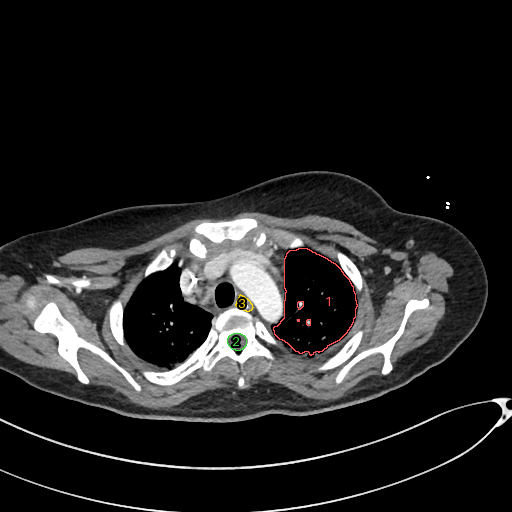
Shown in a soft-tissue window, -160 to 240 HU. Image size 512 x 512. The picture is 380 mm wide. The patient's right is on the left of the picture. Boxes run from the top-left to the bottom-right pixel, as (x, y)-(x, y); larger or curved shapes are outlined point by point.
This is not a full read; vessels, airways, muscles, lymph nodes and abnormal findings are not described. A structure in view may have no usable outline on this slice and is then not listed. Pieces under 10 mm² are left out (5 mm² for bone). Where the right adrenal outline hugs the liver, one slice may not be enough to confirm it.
CT, axial slice, 15-year-old girl, contrast given.
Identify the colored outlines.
1: left lung
2: spinal canal
3: esophagus
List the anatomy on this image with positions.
[{"structure": "spinal canal", "location": ["(227, 333)-(246, 350)"]},
{"structure": "right lung", "location": ["outline (172, 265) (179, 269) (179, 289) (183, 300) (209, 313) (211, 325) (198, 347) (184, 359) (167, 366) (152, 363) (133, 351) (124, 335) (124, 311) (143, 280)"]},
{"structure": "left lung", "location": ["outline (298, 248) (307, 248) (335, 263) (353, 286) (357, 304) (355, 317) (347, 332) (322, 351) (311, 355) (307, 351) (295, 351) (273, 330) (284, 317) (284, 258) (289, 250)"]},
{"structure": "esophagus", "location": ["(235, 294)-(253, 311)"]},
{"structure": "skeleton", "location": ["outline (49, 303) (54, 303) (56, 305) (62, 317) (73, 327) (80, 338) (106, 353) (119, 367) (127, 372) (139, 386) (139, 389) (136, 389) (114, 365) (99, 354) (80, 346) (76, 351) (76, 359) (80, 369) (88, 379) (87, 383) (82, 382) (78, 378) (75, 368) (58, 352) (58, 338) (51, 332) (42, 333) (34, 327) (35, 321)", "(110, 302)-(122, 344)", "outline (233, 308) (248, 314) (251, 317) (250, 319) (242, 315) (231, 315) (221, 330) (227, 331) (237, 327) (245, 327) (250, 322) (255, 328) (256, 322) (260, 322) (272, 337) (274, 343) (262, 338) (257, 333) (254, 337) (269, 352) (270, 357) (252, 355) (240, 362) (226, 355) (220, 358) (210, 369) (206, 370) (202, 365) (169, 385) (155, 383) (146, 377) (146, 372) (168, 372) (186, 362) (207, 339) (211, 330) (218, 335) (221, 333) (216, 328) (215, 322) (221, 314) with a hole (234, 332) (239, 332) (247, 338) (247, 344) (238, 356) (226, 341)", "outline (163, 251) (171, 259) (171, 262) (162, 269) (156, 269) (146, 274) (147, 268)", "(190, 239)-(206, 257)", "(196, 218)-(256, 242)", "(256, 233)-(265, 245)", "(291, 239)-(301, 246)", "outline (358, 332) (361, 332) (361, 338) (352, 354) (340, 364) (334, 367) (322, 369) (321, 368) (333, 358)", "outline (412, 299) (416, 299) (419, 301) (426, 299) (429, 303) (427, 307) (416, 309) (408, 316) (404, 326) (404, 330) (394, 343) (390, 353) (389, 361) (391, 364) (391, 369) (387, 373) (383, 373) (382, 369) (384, 366) (385, 359) (384, 355) (381, 352) (374, 352) (357, 361) (347, 371) (343, 378) (338, 382) (336, 380) (338, 374) (358, 354) (363, 351) (379, 347) (395, 335) (404, 317) (405, 307) (407, 303)", "outline (338, 254) (345, 256) (359, 272) (362, 282) (360, 288) (358, 288) (343, 269) (338, 258)"]},
{"structure": "outer skin contour", "location": ["outline (312, 171) (351, 176) (371, 187) (400, 212) (449, 224) (471, 243) (481, 260) (487, 295) (477, 324) (449, 356) (409, 383) (369, 401) (313, 415) (271, 413) (244, 421) (178, 421) (128, 417) (72, 401) (38, 389) (0, 369) (1, 245) (28, 234) (61, 228) (121, 208) (203, 202) (280, 176)"]}]